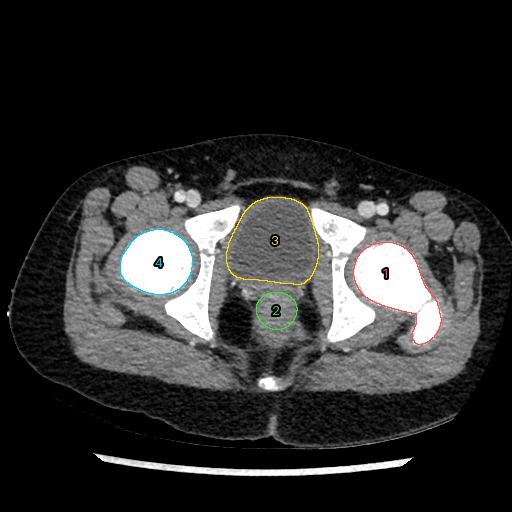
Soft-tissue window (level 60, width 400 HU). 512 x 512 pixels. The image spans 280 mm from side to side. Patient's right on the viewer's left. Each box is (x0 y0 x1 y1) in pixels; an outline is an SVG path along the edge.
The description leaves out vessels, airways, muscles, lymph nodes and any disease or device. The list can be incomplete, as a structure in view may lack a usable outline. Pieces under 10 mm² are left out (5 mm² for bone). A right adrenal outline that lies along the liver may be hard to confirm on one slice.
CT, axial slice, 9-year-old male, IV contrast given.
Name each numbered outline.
1: upper left femur
2: rectum
3: bladder
4: head of the right femur
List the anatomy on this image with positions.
- Head of the right femur: outline M153 229L168 230L181 237L192 255V267L187 281L171 293L153 294L142 291L126 282L120 274V259L130 242L137 235Z; area 11.3 cm²
- Bladder: outline M267 197L291 198L307 208L317 238L318 258L312 275L304 283L243 279L228 269V242L242 214L252 203Z; area 19.7 cm²
- Rectum: (256 292 297 329); area 3.8 cm²
- Upper left femur: outline M379 242L399 244L412 254L425 286L437 301L440 326L434 337L425 343L417 344L412 339L416 323L414 313L387 307L368 299L355 283L353 268L357 256L364 248Z; area 14.8 cm²
- Remaining bones: outline M201 253L208 257H214L207 310L212 336L208 339L200 337L188 330L178 320L169 315L165 308V304L184 293L196 280L200 270Z; outline M233 205H237L239 207L233 227L215 243L213 253H210L205 248L200 249L197 243L188 233L185 227L186 221L201 214L222 210Z; (260 377 277 389); outline M313 208L350 220L365 229L363 238L349 253L340 252L336 257L338 259L347 258L344 266L346 285L362 303L373 310L375 316L370 323L342 340L330 341L327 336L333 317L332 260L334 256L332 247L319 235L314 226L311 214Z
- Body surface (skin): outline M244 134H280L325 142L436 180L481 202L510 232V298L497 338L470 394L447 421L405 437L337 449H298L268 440L207 439L183 433L144 415L95 403L43 377L25 360L10 324V297L26 252L61 194L87 172L116 160Z